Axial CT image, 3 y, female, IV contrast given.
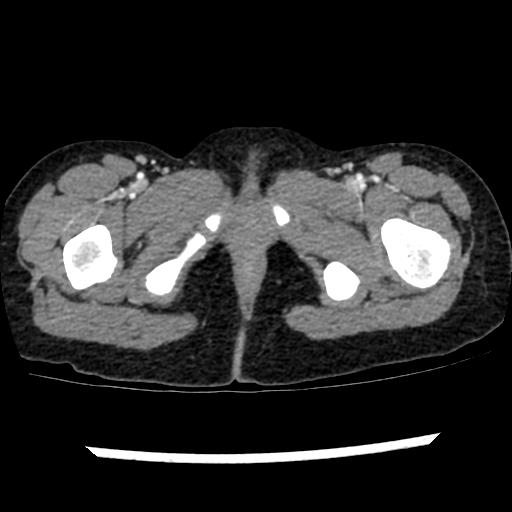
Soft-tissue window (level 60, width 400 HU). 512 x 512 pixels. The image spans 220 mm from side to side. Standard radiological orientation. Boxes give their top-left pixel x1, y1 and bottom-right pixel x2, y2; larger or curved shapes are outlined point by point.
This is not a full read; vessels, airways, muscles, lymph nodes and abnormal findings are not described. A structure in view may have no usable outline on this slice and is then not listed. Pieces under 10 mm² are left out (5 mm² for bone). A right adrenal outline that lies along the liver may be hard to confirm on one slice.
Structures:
| Organ or tissue | Where |
|---|---|
| Right proximal femur | outline [97, 225, 104, 226, 107, 229, 111, 241, 111, 250, 116, 262, 108, 278, 83, 288, 76, 288, 72, 285, 66, 272, 63, 258, 64, 247, 74, 237]; 4.6 cm² |
| Rectum | x1=241 y1=254 x2=257 y2=285 |
| Left proximal femur | outline [390, 219, 402, 220, 431, 230, 448, 243, 447, 266, 435, 283, 428, 287, 414, 285, 404, 279, 393, 267, 381, 234, 382, 226]; 6.1 cm² |
| Other bones | outline [197, 233, 205, 238, 205, 242, 183, 263, 172, 288, 167, 293, 161, 295, 151, 292, 145, 284, 146, 276, 160, 264, 177, 258, 184, 251, 188, 242]; x1=205 y1=214 x2=220 y2=231; x1=273 y1=205 x2=289 y2=225; outline [333, 261, 342, 263, 353, 272, 359, 280, 359, 283, 354, 293, 346, 299, 335, 300, 327, 294, 323, 279, 323, 271] |
| Skin surface | outline [244, 126, 284, 128, 333, 148, 390, 142, 422, 143, 446, 150, 463, 160, 487, 185, 510, 224, 511, 272, 507, 298, 510, 303, 497, 325, 477, 341, 446, 355, 291, 385, 171, 387, 117, 382, 90, 377, 26, 356, 16, 342, 1, 303, 4, 298, 0, 271, 4, 213, 1, 208, 24, 174, 50, 152, 76, 142, 131, 140, 180, 152, 214, 132] |